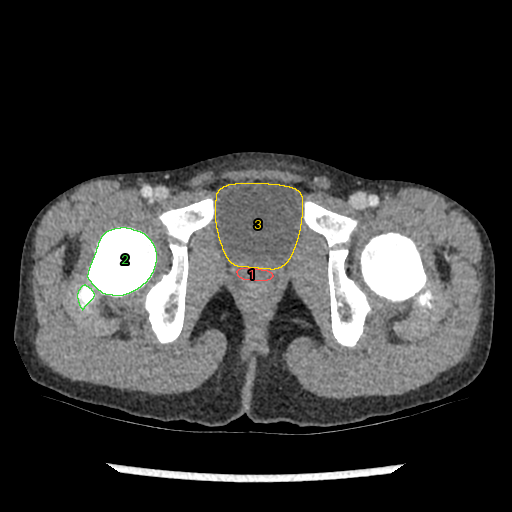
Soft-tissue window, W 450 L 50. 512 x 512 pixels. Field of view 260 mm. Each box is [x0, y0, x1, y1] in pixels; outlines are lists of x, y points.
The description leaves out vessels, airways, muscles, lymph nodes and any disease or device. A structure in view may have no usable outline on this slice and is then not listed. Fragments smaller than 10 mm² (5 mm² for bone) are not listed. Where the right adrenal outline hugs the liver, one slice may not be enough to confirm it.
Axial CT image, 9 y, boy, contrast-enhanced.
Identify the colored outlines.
1: prostate
2: right proximal femur
3: urinary bladder
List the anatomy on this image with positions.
- Right proximal femur: [77, 284, 94, 310]; outline 120,227 144,233 155,247 156,262 150,277 137,289 123,295 105,294 91,283 87,274 101,236 108,230
- Urinary bladder: outline 235,183 279,184 300,192 302,217 298,238 290,258 281,267 237,266 226,257 216,228 215,200 220,188
- Prostate: outline 240,268 255,268 267,270 271,272 273,276 267,280 243,279 239,277 236,272
- Rectum: outline 248,281 261,282 267,284 271,288 271,297 265,311 258,318 253,320 246,312 238,292 239,287 243,283
- Left proximal femur: outline 387,233 400,234 409,238 417,250 423,268 425,275 423,286 406,299 390,299 377,293 368,285 363,275 361,256 364,248 372,239; [418, 291, 432, 309]
- Other bones: outline 171,243 185,246 187,249 188,275 184,320 179,335 170,342 162,343 151,327 145,300 151,288 164,275 167,275 172,268; outline 208,198 213,202 213,215 207,224 198,230 193,231 185,243 168,233 168,229 160,219 160,216 163,213 171,209 185,207; outline 307,201 313,202 327,210 354,220 356,222 356,225 349,234 348,239 345,242 336,243 330,247 325,236 313,230 306,223 304,219 304,204; outline 337,249 347,250 344,260 345,274 365,295 370,307 364,319 362,333 353,346 342,345 334,337 331,328 327,269 330,257 329,252
- Skin surface: outline 238,152 295,155 362,177 419,184 440,192 470,212 487,235 494,264 491,342 485,362 473,380 439,401 330,427 262,424 245,420 211,427 157,421 77,401 39,383 28,370 15,336 22,251 39,212 66,190 93,178 168,170